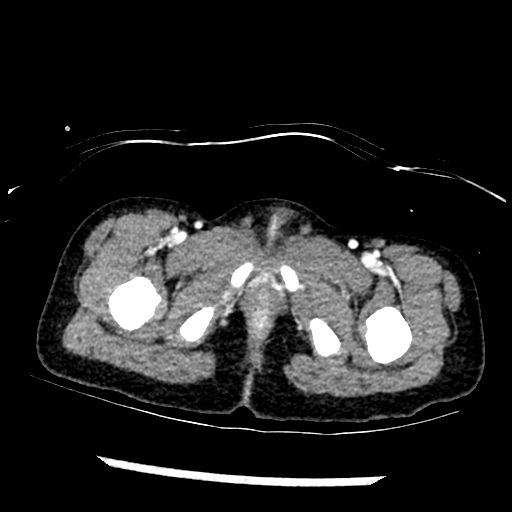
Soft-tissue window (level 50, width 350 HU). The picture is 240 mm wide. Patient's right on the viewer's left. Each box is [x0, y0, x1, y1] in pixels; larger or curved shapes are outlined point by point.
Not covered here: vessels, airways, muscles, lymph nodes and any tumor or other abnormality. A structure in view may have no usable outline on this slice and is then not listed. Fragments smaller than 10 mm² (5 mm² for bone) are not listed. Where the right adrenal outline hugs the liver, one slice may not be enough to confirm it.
Axial CT, boy aged 3, contrast-enhanced.
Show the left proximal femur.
At [365, 307, 411, 363].
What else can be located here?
- Right proximal femur: [109, 277, 161, 331]
- Other bones: outline 204,307 211,307 213,309 213,314 201,336 196,340 189,341 180,334 179,329 188,318; [232, 263, 252, 284]; [280, 265, 301, 290]; [310, 318, 340, 356]
- Skin surface: outline 139,196 174,200 207,215 219,214 251,200 283,199 307,207 348,232 401,234 445,247 468,269 479,299 484,361 477,381 461,397 409,417 332,424 273,422 243,412 203,415 177,411 85,387 54,375 43,365 36,339 40,315 62,253 78,226 95,210 115,200